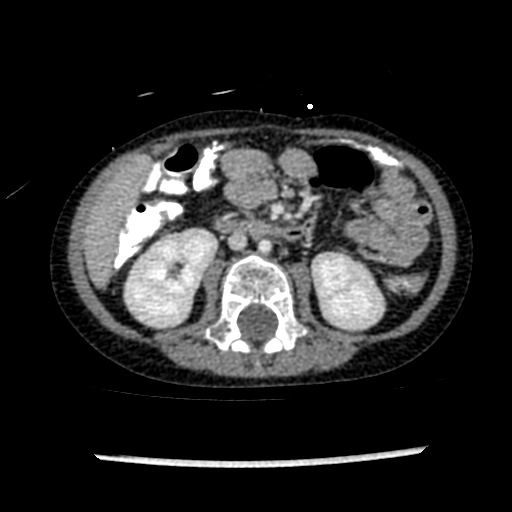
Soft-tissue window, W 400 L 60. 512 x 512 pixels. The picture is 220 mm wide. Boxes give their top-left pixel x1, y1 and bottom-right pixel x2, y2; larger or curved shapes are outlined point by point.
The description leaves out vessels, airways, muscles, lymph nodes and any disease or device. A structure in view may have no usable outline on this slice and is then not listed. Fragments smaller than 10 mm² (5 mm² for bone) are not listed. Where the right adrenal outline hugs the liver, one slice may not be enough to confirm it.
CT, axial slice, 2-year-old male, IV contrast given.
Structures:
Liver at outline [162, 143, 173, 145, 162, 151, 153, 161, 123, 215, 115, 240, 113, 274, 103, 287, 98, 288, 89, 275, 83, 248, 83, 228, 90, 210, 102, 186, 118, 168, 136, 154, 148, 154, 156, 145]. The large intestine is at outline [214, 139, 220, 143, 233, 143, 219, 158, 215, 176, 220, 182, 198, 193, 192, 188, 188, 173, 184, 182, 189, 191, 184, 195, 168, 195, 165, 198, 182, 204, 183, 212, 172, 221, 166, 219, 164, 212, 163, 223, 154, 235, 115, 269, 118, 232, 152, 166, 185, 140, 204, 147]; x1=282 y1=215 x2=317 y2=241; outline [321, 138, 342, 138, 377, 146, 398, 160, 402, 166, 379, 163, 367, 150, 363, 149, 362, 151, 369, 157, 375, 170, 374, 181, 363, 192, 357, 192, 349, 187, 345, 189, 334, 189, 327, 186, 313, 188, 308, 179, 316, 177, 319, 172, 312, 156, 318, 149, 327, 144, 303, 146, 302, 142, 305, 139]; outline [358, 244, 376, 254, 394, 260, 412, 263, 408, 267, 403, 267, 366, 259, 356, 250]; x1=382 y1=269 x2=429 y2=299. The right kidney is at outline [192, 227, 204, 228, 214, 234, 218, 241, 217, 253, 201, 278, 189, 315, 173, 327, 148, 327, 130, 314, 122, 300, 128, 271, 152, 243, 166, 234]. The duodenum is at outline [217, 217, 219, 217, 221, 221, 235, 219, 260, 220, 280, 229, 280, 234, 275, 236, 266, 233, 260, 240, 257, 240, 250, 232, 245, 235, 225, 233, 217, 230, 213, 226, 213, 223]. Small intestine at outline [288, 147, 297, 148, 308, 154, 313, 161, 316, 173, 295, 178, 279, 166, 268, 169, 267, 174, 276, 185, 277, 197, 251, 207, 238, 207, 223, 195, 222, 189, 229, 182, 220, 168, 224, 154, 238, 148, 258, 149, 274, 160]; outline [386, 167, 395, 168, 399, 175, 409, 177, 415, 184, 413, 196, 427, 199, 432, 207, 431, 221, 425, 225, 429, 239, 422, 252, 411, 260, 379, 253, 357, 242, 353, 237, 348, 237, 344, 232, 348, 222, 375, 213, 365, 192, 380, 184, 382, 170]. Left kidney: outline [325, 250, 340, 251, 362, 261, 385, 295, 385, 313, 378, 323, 368, 330, 360, 333, 343, 331, 322, 317, 311, 281, 310, 263, 317, 253]. Skeleton: outline [250, 256, 274, 263, 287, 278, 293, 317, 300, 330, 306, 331, 294, 340, 290, 349, 282, 347, 278, 351, 265, 351, 266, 344, 275, 337, 278, 318, 270, 307, 252, 300, 241, 309, 236, 319, 240, 332, 238, 338, 247, 345, 248, 351, 234, 351, 230, 344, 223, 350, 204, 337, 205, 331, 216, 325, 221, 318, 224, 283, 232, 266]. Outer skin contour at outline [217, 108, 359, 117, 407, 140, 443, 169, 455, 186, 469, 219, 471, 274, 455, 316, 424, 352, 397, 369, 360, 380, 286, 388, 217, 390, 167, 384, 133, 373, 106, 358, 75, 330, 58, 304, 50, 276, 52, 237, 69, 194, 101, 158, 121, 144, 170, 120].